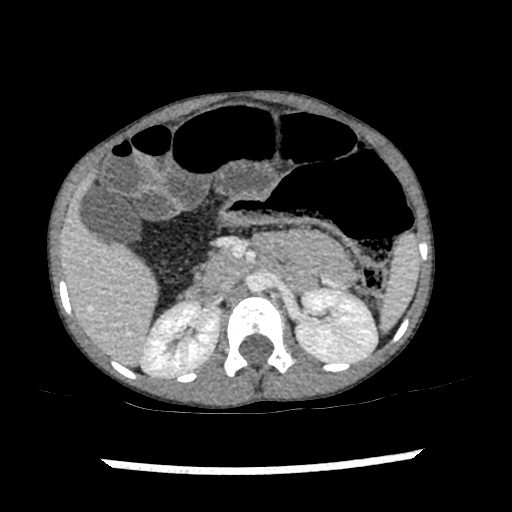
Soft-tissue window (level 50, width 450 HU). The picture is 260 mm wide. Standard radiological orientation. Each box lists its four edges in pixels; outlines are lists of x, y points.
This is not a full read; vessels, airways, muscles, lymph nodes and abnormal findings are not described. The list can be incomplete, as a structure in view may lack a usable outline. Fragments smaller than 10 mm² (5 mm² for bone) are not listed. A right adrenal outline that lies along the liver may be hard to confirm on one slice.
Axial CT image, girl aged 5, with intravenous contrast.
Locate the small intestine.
Outline (157, 124) (169, 128) (171, 159) (187, 173) (207, 177) (232, 162) (246, 160) (269, 162) (277, 177) (260, 194) (229, 195) (211, 190) (195, 207) (163, 221) (149, 221) (127, 198) (101, 185) (99, 176) (102, 161) (112, 147) (134, 132); outline (291, 228) (315, 230) (338, 242) (353, 263) (356, 273) (354, 285) (332, 285) (329, 278) (322, 275) (318, 286) (298, 294) (276, 274) (262, 269) (251, 244) (254, 233).
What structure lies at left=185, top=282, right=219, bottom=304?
Duodenum.
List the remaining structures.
- Spinal canal: left=239, top=335, right=272, bottom=363
- Liver: outline (93, 168) (97, 171) (79, 199) (77, 219) (100, 244) (121, 243) (133, 252) (149, 269) (157, 286) (155, 306) (139, 351) (139, 364) (135, 367) (126, 366) (105, 354) (84, 332) (74, 312) (62, 269) (59, 246) (68, 204) (80, 181)
- Gallbladder: outline (92, 186) (102, 187) (118, 195) (132, 207) (140, 221) (141, 229) (137, 239) (129, 242) (104, 243) (98, 240) (94, 232) (85, 227) (78, 216) (78, 208) (83, 195)
- Spleen: outline (409, 233) (413, 235) (418, 250) (417, 281) (411, 298) (398, 319) (388, 330) (382, 332) (380, 324) (381, 308) (389, 284) (396, 249) (400, 240)
- Stomach: outline (231, 104) (261, 108) (275, 119) (277, 152) (262, 161) (237, 158) (207, 175) (178, 166) (171, 148) (175, 129) (195, 114)
- Pancreas: left=203, top=248, right=247, bottom=292
- Large intestine: outline (292, 110) (323, 114) (347, 124) (387, 163) (413, 208) (416, 226) (395, 243) (381, 302) (376, 310) (356, 291) (357, 261) (350, 248) (332, 230) (305, 223) (228, 227) (218, 220) (220, 211) (229, 200) (261, 196) (278, 180) (280, 174) (272, 162) (280, 151) (277, 116)
- Right kidney: outline (181, 302) (202, 302) (218, 309) (220, 321) (215, 347) (208, 358) (195, 369) (176, 377) (155, 377) (142, 369) (141, 354) (144, 344) (157, 319)
- Left kidney: outline (317, 288) (348, 292) (364, 303) (378, 334) (377, 344) (370, 355) (359, 361) (330, 363) (315, 358) (299, 344) (294, 334) (296, 326) (302, 323) (324, 325) (333, 320) (332, 314) (328, 311) (310, 311) (302, 306) (302, 295)
- Skeleton: left=59, top=281, right=71, bottom=313; left=111, top=361, right=135, bottom=378; left=177, top=373, right=196, bottom=382; outline (249, 297) (264, 298) (279, 312) (282, 322) (282, 342) (284, 349) (293, 361) (283, 372) (268, 363) (274, 345) (266, 335) (258, 331) (246, 335) (238, 346) (238, 351) (246, 361) (246, 365) (237, 369) (232, 376) (229, 376) (225, 370) (224, 364) (229, 350) (227, 333) (229, 317) (233, 309) (242, 300); left=324, top=363, right=348, bottom=371; left=394, top=320, right=408, bottom=341; left=419, top=243, right=427, bottom=259
- Outer skin contour: outline (256, 90) (286, 91) (317, 100) (378, 132) (400, 152) (421, 189) (433, 236) (434, 272) (429, 301) (406, 346) (373, 375) (337, 395) (314, 401) (268, 402) (227, 409) (163, 403) (109, 377) (82, 353) (68, 334) (54, 302) (48, 273) (50, 213) (69, 171) (98, 144) (172, 102) (202, 95)